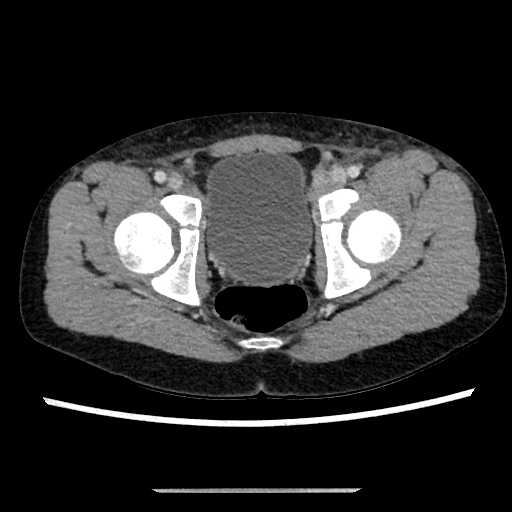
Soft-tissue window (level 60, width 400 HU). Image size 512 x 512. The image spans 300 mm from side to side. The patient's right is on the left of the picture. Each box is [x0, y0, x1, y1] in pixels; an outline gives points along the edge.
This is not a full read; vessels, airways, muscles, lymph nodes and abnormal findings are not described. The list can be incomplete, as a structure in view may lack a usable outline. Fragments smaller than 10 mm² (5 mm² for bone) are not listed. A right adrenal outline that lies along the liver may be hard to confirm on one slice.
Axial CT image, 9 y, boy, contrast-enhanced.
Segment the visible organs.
The urinary bladder is at outline 256,152 289,155 300,163 312,230 311,245 297,270 285,279 267,283 233,277 207,248 207,178 210,169 223,158. Rectum at outline 282,282 296,282 303,286 308,294 309,307 304,315 277,331 268,334 244,333 220,321 212,311 212,298 222,286. Right proximal femur at outline 142,212 157,215 169,227 173,248 173,254 166,264 150,273 136,273 129,270 122,262 114,242 114,234 118,225 125,218. Left proximal femur at [347, 209, 401, 263]. Other bones at outline 182,228 189,230 196,228 199,231 195,264 195,287 199,303 195,305 184,303 161,294 155,290 151,284 151,281 155,277 167,270 177,259 181,250 180,230; [160, 194, 201, 226]; [240, 338, 281, 348]; [318, 188, 358, 221]; outline 333,221 341,222 342,229 340,240 342,246 355,263 361,268 369,270 370,279 364,286 340,296 329,298 325,295 327,264 321,235 321,225. Skin surface at outline 231,112 292,112 374,124 421,140 459,163 487,198 497,223 510,277 509,294 495,323 475,342 413,375 368,391 321,399 265,396 198,399 172,395 100,372 39,344 22,320 18,291 26,234 34,210 47,189 70,167 122,138 177,120.